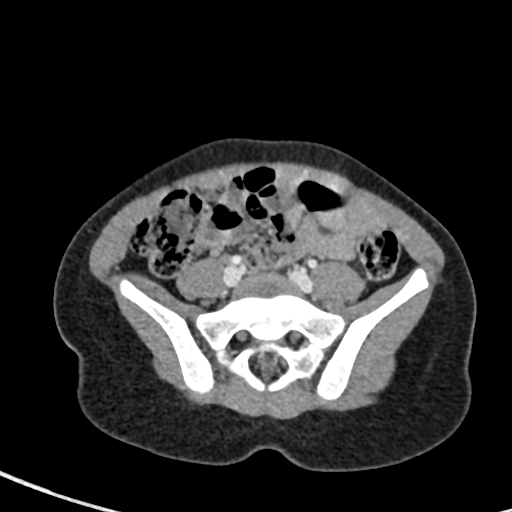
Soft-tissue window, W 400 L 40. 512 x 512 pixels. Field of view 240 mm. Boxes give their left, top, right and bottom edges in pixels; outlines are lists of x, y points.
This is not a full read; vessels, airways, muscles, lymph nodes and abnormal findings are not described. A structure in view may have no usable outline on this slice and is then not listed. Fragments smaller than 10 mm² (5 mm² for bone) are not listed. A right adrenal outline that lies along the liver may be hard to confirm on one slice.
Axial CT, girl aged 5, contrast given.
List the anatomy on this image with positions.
[{"structure": "large intestine", "location": ["outline (177, 186) (188, 186) (198, 191) (203, 196) (205, 205) (199, 219) (196, 249) (191, 261) (180, 274) (171, 278) (160, 278) (150, 271) (146, 257) (133, 253) (128, 243) (136, 222) (150, 213) (168, 190)", "left=356, top=228, right=400, bottom=281"]},
{"structure": "small intestine", "location": ["outline (264, 164) (287, 168) (345, 188) (373, 205) (384, 217) (385, 224) (356, 238) (353, 245) (356, 259) (352, 262) (309, 255) (283, 269) (264, 272) (247, 265) (239, 245) (200, 250) (199, 225) (207, 204) (202, 192) (242, 170)"]},
{"structure": "bones", "location": ["outline (123, 280) (128, 281) (150, 299) (184, 320) (195, 344) (210, 366) (213, 383) (207, 391) (200, 392) (187, 385) (170, 337) (151, 315) (121, 292) (120, 284)", "outline (281, 295) (298, 297) (323, 312) (339, 316) (344, 324) (333, 340) (321, 349) (322, 356) (308, 376) (298, 377) (276, 390) (269, 387) (289, 370) (289, 365) (277, 350) (263, 346) (273, 344) (298, 352) (311, 343) (309, 338) (294, 329) (270, 340) (257, 338) (247, 329) (234, 332) (222, 349) (222, 359) (231, 363) (245, 350) (252, 350) (247, 367) (263, 385) (263, 389) (259, 390) (232, 370) (229, 363) (219, 359) (219, 351) (198, 328) (197, 319) (243, 298) (269, 299)", "outline (418, 269) (425, 273) (427, 286) (385, 315) (368, 332) (356, 354) (347, 382) (341, 393) (333, 399) (326, 399) (321, 396) (317, 390) (322, 374) (350, 325) (358, 318) (376, 310) (391, 299)"]},
{"structure": "skin surface", "location": ["outline (224, 137) (310, 140) (340, 149) (397, 186) (452, 236) (472, 279) (476, 309) (470, 361) (470, 403) (461, 424) (443, 442) (397, 465) (359, 474) (319, 473) (271, 452) (258, 453) (226, 466) (201, 467) (168, 461) (120, 441) (101, 431) (85, 416) (77, 397) (75, 361) (60, 335) (54, 316) (54, 286) (62, 257) (83, 223) (132, 181) (193, 146)"]}]